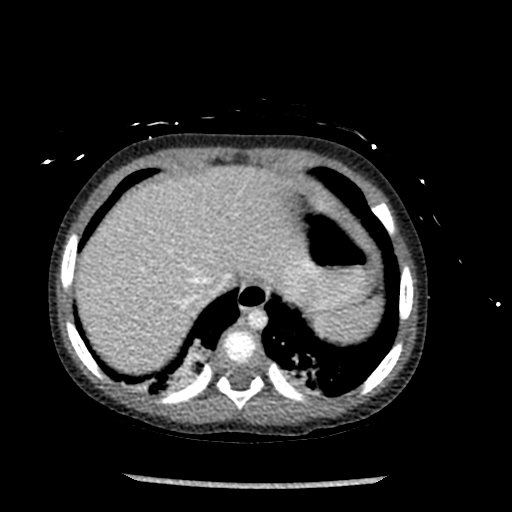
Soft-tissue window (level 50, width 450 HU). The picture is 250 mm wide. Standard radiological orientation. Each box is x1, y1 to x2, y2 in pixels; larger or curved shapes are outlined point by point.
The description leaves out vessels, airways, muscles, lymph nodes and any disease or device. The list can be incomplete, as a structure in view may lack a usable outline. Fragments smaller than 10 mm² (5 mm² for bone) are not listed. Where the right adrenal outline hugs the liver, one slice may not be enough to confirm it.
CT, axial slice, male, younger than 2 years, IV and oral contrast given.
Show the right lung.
Outline [148, 169, 154, 171, 150, 175, 134, 183, 124, 190, 107, 208, 93, 230, 86, 236, 86, 230, 95, 214, 109, 203, 118, 185, 131, 174, 140, 170]; outline [233, 291, 236, 293, 235, 302, 238, 315, 234, 321, 221, 331, 214, 346, 207, 347, 202, 342, 202, 339, 197, 336, 194, 336, 187, 343, 192, 329, 203, 311, 217, 299]; about 5.2 cm² on this slice.
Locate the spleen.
Outline [376, 295, 382, 297, 382, 308, 379, 318, 372, 330, 356, 341, 330, 341, 321, 336, 308, 320, 308, 317, 312, 314, 332, 314, 339, 312]; about 5.1 cm² on this slice.
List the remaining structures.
Spinal canal: x1=228 y1=365 x2=252 y2=388
Left lung: outline [319, 167, 339, 172, 361, 190, 389, 236, 399, 269, 398, 327, 394, 341, 359, 385, 337, 396, 327, 396, 322, 392, 316, 384, 313, 370, 285, 369, 266, 355, 261, 334, 268, 316, 263, 305, 256, 300, 258, 289, 267, 297, 279, 296, 301, 312, 319, 338, 341, 346, 363, 341, 380, 321, 385, 303, 380, 252, 359, 221, 312, 175, 311, 171]; about 23.8 cm² on this slice
Esophagus: x1=237 y1=283 x2=269 y2=310; about 1.7 cm² on this slice
Liver: outline [228, 164, 266, 168, 301, 185, 300, 190, 291, 194, 290, 202, 297, 219, 306, 266, 303, 310, 268, 282, 249, 278, 201, 308, 179, 347, 163, 366, 135, 374, 113, 369, 90, 342, 78, 312, 75, 271, 82, 250, 111, 208, 137, 186, 179, 172]; about 76.8 cm² on this slice
Stomach: outline [297, 193, 309, 194, 331, 208, 353, 228, 370, 251, 375, 266, 374, 280, 362, 300, 332, 312, 316, 312, 309, 308, 305, 244, 292, 202, 292, 197]; about 15.2 cm² on this slice
Skeleton: x1=61 y1=235 x2=76 y2=287; outline [68, 323, 73, 326, 87, 351, 95, 362, 97, 371, 101, 376, 100, 377, 93, 373, 84, 364, 76, 353, 68, 335]; outline [206, 365, 209, 366, 211, 374, 209, 380, 203, 389, 186, 400, 174, 403, 164, 403, 162, 401, 164, 398, 168, 396, 169, 393, 178, 392, 191, 384, 192, 382, 190, 380, 195, 380, 202, 373]; outline [222, 377, 224, 377, 228, 381, 229, 386, 232, 390, 239, 392, 248, 390, 250, 388, 252, 381, 256, 377, 260, 378, 263, 385, 258, 391, 248, 398, 241, 407, 238, 407, 235, 402, 225, 393, 222, 392, 218, 387, 217, 383]; x1=224 y1=332 x2=255 y2=361; outline [272, 364, 276, 366, 285, 380, 301, 395, 302, 398, 300, 400, 288, 397, 276, 389, 269, 374, 269, 368]; outline [398, 344, 401, 345, 401, 350, 396, 362, 388, 374, 369, 391, 363, 393, 362, 392, 365, 386, 365, 382, 384, 358]; x1=372 y1=203 x2=393 y2=232; x1=400 y1=267 x2=412 y2=318
Outer skin contour: outline [169, 132, 299, 134, 326, 138, 361, 153, 387, 179, 407, 210, 419, 237, 428, 297, 421, 356, 409, 381, 386, 406, 353, 423, 292, 437, 186, 434, 117, 413, 90, 397, 72, 379, 56, 350, 49, 319, 48, 275, 56, 235, 77, 194, 107, 159, 132, 142]